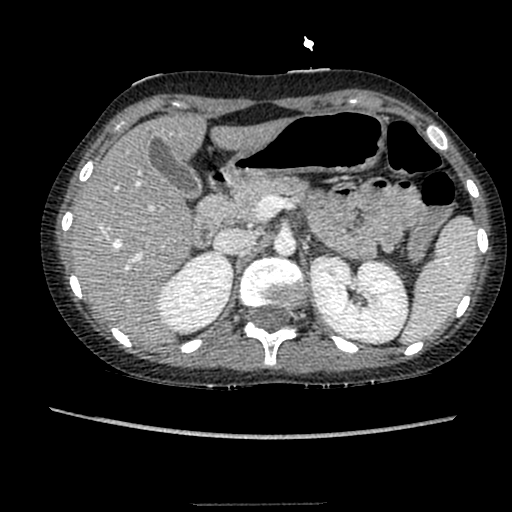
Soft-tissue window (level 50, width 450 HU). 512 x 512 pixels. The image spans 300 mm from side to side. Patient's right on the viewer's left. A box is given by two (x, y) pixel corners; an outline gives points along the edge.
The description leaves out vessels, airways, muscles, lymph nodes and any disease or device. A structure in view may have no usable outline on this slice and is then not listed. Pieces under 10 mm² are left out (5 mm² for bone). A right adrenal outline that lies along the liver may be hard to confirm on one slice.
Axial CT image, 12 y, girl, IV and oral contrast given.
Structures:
| Label | Position |
|---|---|
| Liver | outline (169, 115) (205, 118) (205, 132) (197, 150) (185, 161) (159, 131) (150, 133) (145, 143) (148, 166) (187, 204) (191, 245) (188, 256) (160, 283) (155, 294) (157, 317) (175, 340) (163, 346) (144, 347) (135, 345) (125, 333) (100, 318) (88, 304) (74, 270) (71, 228) (78, 198) (106, 153) (132, 128); outline (292, 115) (293, 117) (268, 140) (252, 147) (243, 149) (221, 149) (215, 146) (210, 139) (209, 133) (213, 126) (248, 126) (261, 124) |
| Gallbladder | outline (153, 133) (161, 135) (170, 144) (175, 155) (187, 165) (199, 179) (201, 190) (195, 197) (188, 198) (180, 193) (150, 166) (147, 158) (146, 145) (149, 137) |
| Right kidney | outline (209, 252) (222, 255) (231, 266) (233, 277) (227, 301) (220, 313) (205, 326) (187, 334) (176, 332) (167, 327) (160, 315) (158, 308) (160, 290) (187, 262) |
| Duodenum | (193, 222)-(215, 248); (209, 167)-(230, 191) |
| Pancreas | outline (272, 176) (291, 176) (306, 181) (310, 185) (306, 200) (303, 203) (298, 203) (282, 194) (266, 195) (256, 205) (255, 215) (258, 220) (254, 223) (231, 221) (216, 225) (205, 222) (198, 217) (197, 205) (204, 196) (215, 193) (227, 194) (231, 187) (238, 182) |
| Stomach | outline (344, 109) (371, 112) (381, 118) (382, 151) (377, 162) (370, 167) (347, 172) (310, 171) (245, 177) (229, 172) (227, 163) (233, 154) (265, 144) (291, 121) (309, 114) |
| Spinal canal | (254, 305)-(287, 329) |
| Small intestine | outline (372, 177) (385, 178) (392, 185) (399, 179) (410, 181) (417, 190) (421, 212) (390, 253) (378, 244) (372, 257) (347, 258) (317, 239) (306, 221) (304, 207) (315, 187) (329, 190) (340, 182) (361, 184) |
| Left kidney | outline (322, 256) (341, 258) (354, 272) (365, 262) (380, 262) (397, 275) (405, 290) (407, 317) (392, 339) (383, 343) (357, 341) (340, 335) (326, 323) (316, 305) (310, 280) (310, 264) |
| Large intestine | outline (393, 119) (407, 120) (417, 128) (441, 154) (444, 167) (456, 186) (456, 200) (451, 212) (423, 258) (416, 262) (410, 257) (407, 246) (410, 235) (422, 216) (424, 205) (417, 185) (409, 178) (392, 172) (387, 166) (386, 126) |
| Spleen | outline (460, 216) (469, 218) (476, 232) (475, 260) (467, 285) (453, 310) (435, 329) (420, 339) (403, 344) (400, 339) (410, 315) (418, 275) (432, 258) (436, 242) (445, 226) |
| Bones | (62, 213)-(71, 229); (70, 276)-(81, 296); (80, 163)-(92, 180); (112, 329)-(130, 346); (182, 340)-(200, 352); outline (263, 258) (286, 259) (299, 269) (301, 277) (290, 283) (270, 284) (259, 293) (265, 300) (264, 303) (260, 305) (247, 305) (243, 302) (240, 296) (242, 277) (251, 264); outline (249, 323) (268, 333) (273, 333) (285, 328) (291, 330) (294, 333) (293, 337) (284, 340) (277, 347) (275, 354) (275, 362) (273, 364) (270, 365) (265, 362) (265, 349) (263, 344) (257, 338) (250, 337) (247, 335) (245, 328); (333, 336)-(356, 352); (405, 342)-(421, 355); (427, 126)-(447, 149); (456, 296)-(469, 315); (467, 181)-(477, 196); (477, 230)-(487, 251) |
| Skin surface | outline (305, 68) (360, 70) (404, 86) (422, 100) (483, 165) (499, 195) (510, 237) (510, 252) (495, 302) (481, 328) (464, 349) (432, 371) (407, 379) (353, 387) (314, 387) (276, 382) (231, 389) (198, 389) (137, 379) (111, 367) (68, 326) (50, 294) (44, 275) (40, 226) (46, 200) (60, 169) (108, 105) (143, 78) (185, 70) (275, 75) |